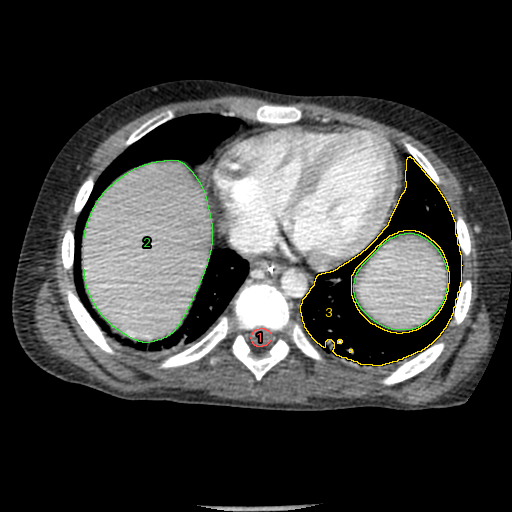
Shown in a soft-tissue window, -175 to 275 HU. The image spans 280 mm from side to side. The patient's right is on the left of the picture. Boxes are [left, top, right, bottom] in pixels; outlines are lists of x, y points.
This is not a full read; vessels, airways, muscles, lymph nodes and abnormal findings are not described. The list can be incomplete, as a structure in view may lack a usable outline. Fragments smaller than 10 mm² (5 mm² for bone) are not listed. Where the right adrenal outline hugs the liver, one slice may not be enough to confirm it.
CT, axial slice, 12 y, boy, with intravenous and oral contrast.
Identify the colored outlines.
1: spinal canal
2: liver
3: left lung
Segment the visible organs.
| Organ or tissue | Where |
|---|---|
| Right lung | [74, 255, 86, 302]; outline 190,114 217,114 236,118 240,122 236,130 223,139 203,161 191,162 174,157 151,159 117,175 93,201 78,243 75,237 78,218 102,173 145,135 170,120; outline 223,249 233,251 248,265 245,278 224,309 196,338 189,341 188,336 184,333 175,344 169,347 163,344 157,346 156,344 170,337 183,326 202,287 212,254 |
| Liver | outline 164,160 184,163 200,182 212,223 212,244 202,278 178,326 166,337 142,342 112,326 94,305 84,280 83,237 92,208 110,185 134,168; outline 404,233 418,234 438,249 447,269 447,288 441,305 424,323 412,329 391,329 371,319 360,308 354,297 353,283 358,269 381,244 |
| Heart | outline 302,123 342,123 379,131 395,144 403,165 398,198 386,224 356,255 324,272 244,259 223,239 212,201 211,167 223,142 261,126 |
| Spinal canal | [250, 328, 271, 346] |
| Esophagus | [267, 265, 275, 275] |
| Left lung | outline 409,156 436,185 455,221 462,265 459,291 446,327 427,347 382,365 360,364 336,355 330,339 325,342 325,347 317,343 304,327 300,305 318,274 332,271 359,254 388,224 406,186 406,159 with a hole 404,230 418,231 440,248 447,263 449,282 446,298 431,320 415,330 397,333 371,323 359,311 351,294 351,276 378,245 390,235 |
| Bones | outline 68,231 71,233 73,237 73,259 72,263 68,267 65,267 62,261 61,247 63,238; outline 68,292 70,292 77,298 97,326 106,344 111,350 110,352 107,352 102,349 82,329 74,317 69,306; [74, 180, 92, 211]; outline 166,110 171,111 172,115 170,118 156,125 131,143 126,143 135,131 138,130 149,120 153,121 157,117 159,117 161,115 160,113; outline 223,318 227,320 228,329 224,337 218,341 208,352 198,359 181,365 165,365 165,363 170,358 200,342 214,329; outline 240,335 244,339 249,348 247,356 254,361 269,358 271,356 269,352 270,350 279,340 282,340 287,345 287,353 282,359 280,359 269,368 259,379 257,379 255,374 234,353 233,345 236,338; outline 255,284 266,284 267,287 272,286 284,297 288,305 289,316 287,322 281,328 272,329 263,325 256,325 252,328 243,326 242,320 236,312 235,301 247,286; outline 263,106 293,107 300,112 300,116 295,120 284,123 261,121 257,117 257,111; outline 296,325 308,343 317,353 317,358 306,354 293,339 293,329; outline 438,344 442,345 442,349 437,357 427,367 401,381 389,384 385,382 385,380 389,378 406,362; outline 407,144 416,149 428,161 435,171 439,179 438,181 435,181 416,158 409,152 408,147 406,145; outline 467,281 471,285 470,303 465,317 459,323 455,316 455,309 460,290; [456, 219, 470, 253] |
| Skin surface | outline 190,79 224,81 295,95 354,95 391,100 431,115 470,145 491,175 510,215 511,272 510,299 493,350 477,383 462,402 449,407 418,410 353,407 288,411 124,399 56,377 27,355 14,328 12,294 28,222 52,162 72,135 108,105 149,86 |